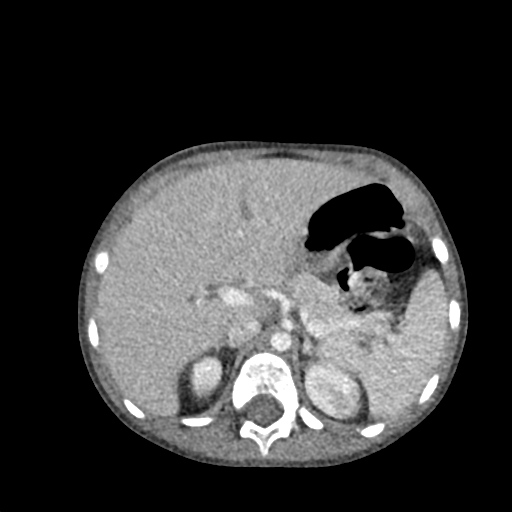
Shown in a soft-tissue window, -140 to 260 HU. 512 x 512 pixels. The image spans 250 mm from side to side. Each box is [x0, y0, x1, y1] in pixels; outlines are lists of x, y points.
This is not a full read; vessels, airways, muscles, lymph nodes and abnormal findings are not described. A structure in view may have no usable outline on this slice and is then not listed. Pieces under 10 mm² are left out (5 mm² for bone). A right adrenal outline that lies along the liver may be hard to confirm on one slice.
CT, axial slice, 5-year-old female, with contrast.
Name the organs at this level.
Liver, right kidney, right adrenal, vertebral canal, pancreas, stomach, left adrenal, left kidney, spleen and large bowel.
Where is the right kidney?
At [189, 357, 221, 399].
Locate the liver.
Outline 266,159 324,164 359,172 370,179 329,195 310,210 301,230 295,267 281,283 263,285 235,278 205,285 192,295 193,301 219,299 233,306 268,304 271,312 264,319 241,318 232,322 222,339 197,354 181,370 177,381 179,405 176,412 173,415 154,413 124,393 110,370 104,351 98,293 118,240 144,205 177,182 211,168.
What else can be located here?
- Right adrenal: [215, 342, 233, 350]
- Vertebral canal: [247, 395, 280, 423]
- Pancreas: outline 300,273 310,274 326,283 331,290 336,305 342,311 353,316 376,317 387,322 390,326 388,335 382,341 369,343 348,334 330,334 321,324 310,323 307,308 292,294 289,288 290,280
- Stomach: outline 371,181 386,182 396,191 407,215 405,229 389,234 358,233 341,246 333,263 326,269 320,272 302,269 299,255 304,228 311,212 328,198
- Left adrenal: [302, 336, 315, 355]
- Left kidney: [304, 361, 360, 418]
- Spleen: outline 430,270 440,275 445,291 446,330 441,353 424,385 402,413 391,418 374,417 361,381 323,359 317,350 318,342 328,336 344,335 363,348 386,345 402,326 414,287
- Large bowel: outline 360,234 404,235 413,242 417,257 414,266 396,281 376,308 355,315 338,305 334,295 334,281 337,270 347,263 344,251 346,244
- Bone: [88, 320, 98, 346]; [95, 252, 108, 272]; [124, 399, 143, 417]; [182, 417, 211, 426]; outline 265,352 279,357 289,368 298,406 293,419 297,429 292,428 286,437 275,439 267,448 267,452 263,454 258,443 251,437 243,437 240,430 246,421 266,428 283,415 284,407 271,393 259,392 237,408 233,403 232,392 234,383 246,361 256,354; [300, 407, 322, 429]; [361, 423, 383, 437]; [420, 375, 438, 402]; [432, 238, 448, 262]; [448, 300, 459, 328]
- Body surface (skin): outline 227,140 320,142 373,148 407,166 437,204 463,269 468,307 465,341 455,373 436,407 415,428 383,449 347,463 325,467 232,467 204,463 178,455 134,432 113,413 96,389 80,347 78,289 84,258 98,226 120,194 150,166 179,150